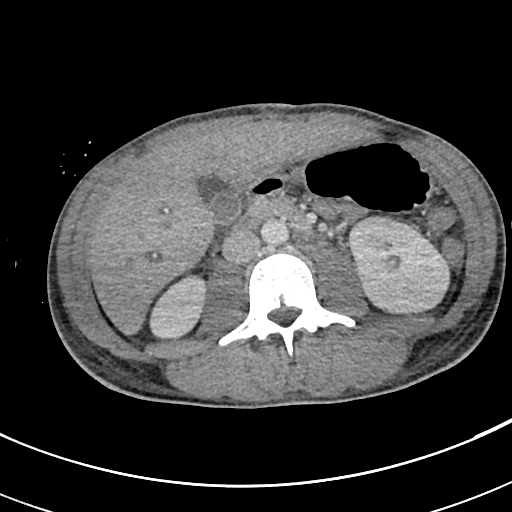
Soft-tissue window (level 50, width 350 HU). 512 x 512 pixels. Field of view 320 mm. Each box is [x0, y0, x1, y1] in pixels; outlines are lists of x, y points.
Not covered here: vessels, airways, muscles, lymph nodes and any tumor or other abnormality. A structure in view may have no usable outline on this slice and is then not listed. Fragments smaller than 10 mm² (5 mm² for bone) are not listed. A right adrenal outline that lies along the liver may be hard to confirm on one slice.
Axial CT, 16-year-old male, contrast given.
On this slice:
Liver at outline 282,120 354,124 375,130 380,136 293,160 244,189 235,189 217,175 201,175 196,181 196,189 214,229 211,240 191,268 168,281 156,293 140,328 132,335 123,333 102,307 89,267 94,225 112,184 140,158 182,138 236,125. The right kidney is at [150, 276, 205, 339]. Gallbladder: [209, 191, 240, 224]. Duodenum at [247, 175, 284, 197]. Pancreas: outline 271,198 286,198 290,200 302,213 306,222 303,225 300,225 293,222 285,216 271,215 264,218 257,218 248,214 257,205. The stomach is at outline 374,141 403,145 429,174 433,190 418,211 394,215 365,209 345,199 322,199 300,185 287,184 283,178 290,167 299,166 318,154. Small intestine at [292, 229, 327, 247]; [309, 200, 366, 223]. Left kidney: outline 371,216 392,218 413,228 446,262 449,282 445,294 435,306 421,312 393,313 377,307 369,299 350,245 350,231 353,225. Large intestine at [427, 206, 456, 231]; [441, 237, 464, 267]. Bones at outline 274,254 289,254 300,259 310,271 318,303 330,312 353,320 354,324 348,326 336,321 326,326 318,325 312,332 303,327 298,328 292,334 291,354 279,332 271,332 263,339 254,334 221,345 219,341 239,326 249,313 249,282 254,267 with a hole 282,303 302,310 286,328 270,321 266,316. The skin surface is at outline 259,102 328,102 371,110 441,137 463,153 482,174 505,221 507,258 495,315 481,340 462,360 423,381 372,397 338,403 240,409 132,397 96,380 71,356 52,320 46,269 54,227 74,187 103,158 164,122 196,112.